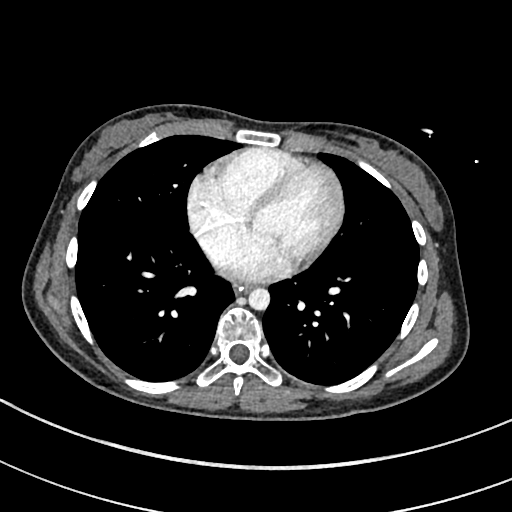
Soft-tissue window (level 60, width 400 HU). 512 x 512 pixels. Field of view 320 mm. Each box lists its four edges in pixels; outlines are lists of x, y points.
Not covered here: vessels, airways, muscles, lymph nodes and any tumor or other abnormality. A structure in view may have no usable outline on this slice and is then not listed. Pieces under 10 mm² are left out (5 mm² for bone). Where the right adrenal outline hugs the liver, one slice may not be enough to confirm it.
Pediatric CT, axial slice, female, 16 years old, contrast given.
Structures:
Right breast: outline (163, 110) (179, 112) (185, 118) (178, 121) (159, 123) (150, 127) (107, 155) (77, 183) (73, 184) (71, 182) (70, 173) (72, 166) (87, 144) (104, 125) (130, 116)
Right lung: outline (171, 136) (204, 136) (237, 145) (205, 164) (189, 183) (185, 197) (187, 231) (209, 264) (210, 274) (229, 284) (233, 299) (219, 314) (209, 348) (194, 369) (174, 379) (150, 381) (117, 365) (102, 350) (92, 332) (76, 287) (78, 225) (99, 182) (116, 164) (135, 150) with a hole (142, 270) (152, 271) (156, 276) (143, 278) (139, 274) with a hole (190, 284) (198, 288) (195, 296) (173, 298) (177, 290) with a hole (174, 308) (179, 314) (176, 318) (169, 315) (169, 310)
Heart: outline (258, 146) (285, 150) (326, 165) (339, 181) (344, 208) (337, 231) (305, 268) (265, 284) (233, 281) (221, 276) (193, 235) (187, 211) (188, 191) (202, 169) (230, 152)
Spinal canal: left=229, top=344, right=248, bottom=362
Esophagus: left=233, top=283, right=252, bottom=296
Left lung: outline (323, 154) (352, 162) (390, 190) (409, 219) (419, 249) (417, 287) (393, 340) (356, 375) (328, 384) (306, 381) (287, 371) (276, 360) (262, 324) (272, 298) (270, 287) (308, 270) (336, 236) (343, 234) (341, 229) (346, 213) (344, 189) (336, 172) (320, 158) with a hole (338, 275) (352, 278) (348, 282) (338, 282) (335, 279) with a hole (331, 285) (339, 285) (342, 289) (335, 296) (330, 296) (327, 289) with a hole (299, 299) (306, 304) (302, 312) (295, 307) with a hole (342, 311) (346, 311) (350, 315) (349, 328) (346, 327)
Left breast: outline (334, 128) (378, 136) (409, 152) (425, 169) (435, 186) (445, 217) (443, 229) (435, 232) (430, 227) (411, 194) (389, 174) (367, 158) (333, 140) (329, 133)
Skeleton: left=65, top=238, right=77, bottom=267; outline (73, 296) (78, 301) (87, 322) (91, 342) (88, 341) (81, 332) (72, 313) (71, 299); outline (93, 181) (95, 182) (95, 187) (86, 204) (81, 209) (79, 209) (77, 206) (78, 198) (83, 190); left=126, top=380, right=177, bottom=394; left=140, top=132, right=158, bottom=146; outline (233, 308) (247, 310) (257, 320) (261, 332) (258, 345) (260, 348) (264, 345) (268, 347) (267, 355) (263, 355) (261, 350) (258, 355) (279, 374) (281, 382) (278, 385) (273, 386) (250, 371) (240, 374) (226, 372) (206, 386) (200, 386) (197, 383) (200, 372) (210, 367) (221, 356) (218, 345) (218, 327) (220, 320) with a hole (236, 343) (246, 345) (250, 351) (249, 358) (241, 365) (234, 363) (228, 356) (229, 349); left=233, top=377, right=243, bottom=395; left=236, top=130, right=279, bottom=146; outline (372, 366) (375, 366) (376, 369) (371, 377) (355, 389) (347, 392) (330, 392) (326, 389) (351, 380); outline (360, 162) (363, 162) (371, 166) (382, 175) (389, 183) (389, 186) (388, 187) (383, 184) (365, 170) (360, 165); outline (434, 338) (437, 339) (435, 347) (422, 358) (403, 367) (389, 376) (386, 375) (390, 370) (411, 359) (426, 343); outline (414, 304) (416, 304) (418, 307) (417, 317) (407, 334) (401, 337) (400, 336) (402, 324) (410, 308); left=412, top=221, right=426, bottom=244; left=418, top=260, right=428, bottom=284
Outer skin contour: outline (156, 104) (197, 104) (276, 123) (350, 124) (382, 134) (416, 154) (441, 183) (455, 222) (454, 235) (469, 319) (469, 340) (463, 358) (453, 371) (424, 393) (386, 409) (321, 423) (298, 423) (291, 420) (213, 421) (153, 411) (101, 391) (65, 365) (40, 338) (26, 314) (22, 279) (28, 258) (62, 175) (78, 147) (112, 118)